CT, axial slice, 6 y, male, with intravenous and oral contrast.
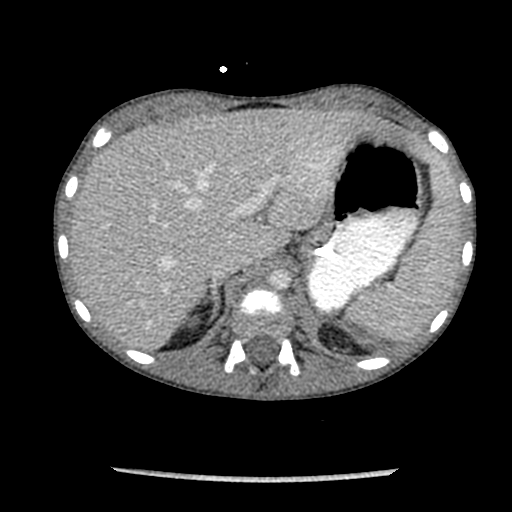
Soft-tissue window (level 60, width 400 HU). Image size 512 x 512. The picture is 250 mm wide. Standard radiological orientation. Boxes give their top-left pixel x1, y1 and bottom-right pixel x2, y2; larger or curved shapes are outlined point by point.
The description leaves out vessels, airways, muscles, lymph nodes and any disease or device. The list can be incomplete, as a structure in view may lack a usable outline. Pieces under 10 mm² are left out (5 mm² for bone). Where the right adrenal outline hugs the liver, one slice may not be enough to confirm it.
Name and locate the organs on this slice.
Liver: outline [332, 108, 356, 109, 386, 118, 420, 139, 427, 154, 422, 155, 407, 141, 388, 133, 366, 133, 353, 139, 341, 152, 316, 218, 268, 256, 208, 284, 166, 338, 155, 347, 129, 345, 99, 322, 78, 286, 71, 232, 82, 179, 102, 150, 140, 128, 176, 118, 252, 110]; 107.2 cm². Right adrenal gland: x1=200 y1=288 x2=220 y2=319. Spinal canal: x1=245 y1=334 x2=278 y2=367. Stomach: outline [370, 137, 396, 142, 420, 159, 429, 180, 428, 202, 413, 240, 392, 269, 355, 296, 336, 315, 325, 317, 315, 313, 308, 304, 296, 246, 320, 219, 347, 150]; 35.7 cm². The spleen is at outline [432, 152, 439, 153, 448, 166, 461, 203, 463, 242, 453, 289, 444, 307, 415, 339, 397, 342, 367, 335, 351, 327, 344, 312, 369, 288, 392, 281, 415, 243, 432, 206, 427, 165, 427, 158]; 23.3 cm². Bones: x1=58 y1=236 x2=68 y2=257; x1=65 y1=177 x2=78 y2=196; x1=75 y1=300 x2=90 y2=321; x1=93 y1=129 x2=111 y2=146; x1=127 y1=350 x2=153 y2=364; x1=225 y1=341 x2=245 y2=372; x1=241 y1=290 x2=279 y2=312; x1=278 y1=341 x2=299 y2=375; x1=358 y1=357 x2=388 y2=369; x1=428 y1=131 x2=448 y2=152; x1=430 y1=310 x2=447 y2=331; x1=459 y1=182 x2=471 y2=202; x1=462 y1=242 x2=472 y2=265. Skin surface: outline [330, 84, 373, 86, 408, 104, 449, 139, 473, 188, 477, 218, 473, 267, 457, 310, 433, 344, 403, 368, 376, 383, 329, 397, 291, 401, 254, 401, 187, 391, 137, 373, 101, 349, 82, 330, 68, 306, 56, 269, 52, 241, 58, 187, 88, 131, 119, 104, 162, 90, 193, 88, 245, 97, 267, 97].